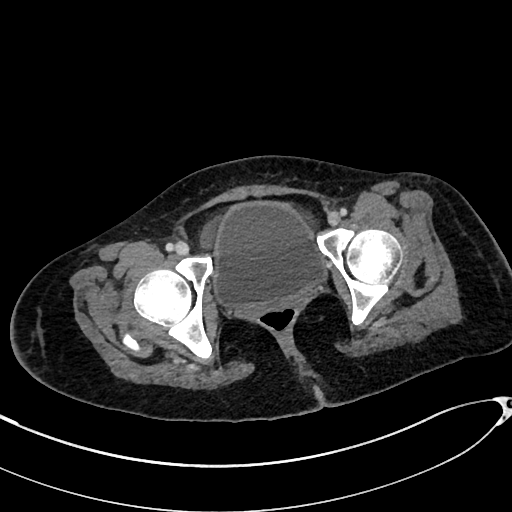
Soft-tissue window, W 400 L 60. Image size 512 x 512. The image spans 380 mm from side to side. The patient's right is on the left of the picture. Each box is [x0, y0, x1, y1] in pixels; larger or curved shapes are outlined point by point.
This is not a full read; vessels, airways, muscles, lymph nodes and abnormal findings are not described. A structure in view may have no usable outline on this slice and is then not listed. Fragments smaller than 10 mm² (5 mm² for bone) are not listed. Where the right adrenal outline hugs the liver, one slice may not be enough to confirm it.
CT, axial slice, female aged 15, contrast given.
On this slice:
| Organ or tissue | Where |
|---|---|
| Bladder | outline 254,200 283,201 299,213 311,231 326,276 293,295 225,305 215,297 212,285 213,247 218,226 230,207 |
| Rectum | outline 283,307 294,307 297,310 297,315 291,327 292,347 288,352 284,351 277,336 270,329 256,319 256,317 264,311 |
| Head of the right femur | outline 127,334 130,335 138,343 140,348 138,351 129,348 122,342 123,337; outline 162,269 172,271 181,276 191,291 189,310 183,318 170,326 156,323 144,317 135,309 133,302 135,289 140,279 149,272 |
| Head of the left femur | outline 367,229 389,232 401,247 403,256 400,265 392,278 386,283 373,284 362,281 352,274 348,266 346,258 350,243 358,233 |
| Remaining bones | outline 190,257 209,257 212,263 212,271 204,282 202,292 202,324 211,346 211,353 207,358 196,355 185,344 168,333 169,328 183,319 196,304 197,292 194,288 194,283 175,268 183,259; outline 338,228 351,230 354,233 340,253 342,259 347,263 351,274 362,282 373,285 385,284 387,286 387,291 371,307 362,322 358,324 352,321 352,298 347,282 332,260 320,250 317,243 317,237 319,235 323,235 |
| Body surface (skin) | outline 267,155 310,158 372,172 415,172 433,176 452,186 477,213 510,261 510,347 488,355 461,359 346,405 284,419 242,423 166,421 96,407 49,388 22,366 12,348 10,322 21,293 42,268 118,224 189,174 224,162 |